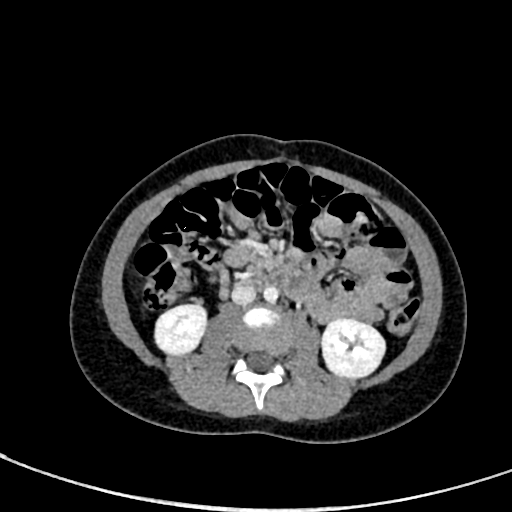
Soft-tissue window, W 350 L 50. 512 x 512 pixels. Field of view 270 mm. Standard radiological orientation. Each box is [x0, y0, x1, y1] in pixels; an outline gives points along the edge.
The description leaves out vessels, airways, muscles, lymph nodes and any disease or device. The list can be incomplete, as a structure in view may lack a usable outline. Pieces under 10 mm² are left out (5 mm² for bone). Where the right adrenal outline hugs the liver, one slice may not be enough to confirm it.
Pediatric CT, axial slice, 4 y, girl, contrast given.
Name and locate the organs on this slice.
Large bowel: outline 147,243 165,246 181,266 192,269 196,275 195,289 180,301 159,312 151,311 144,306 142,292 145,281 133,266 135,252 140,246; [386, 296, 421, 337]
Small bowel: outline 273,161 307,168 359,192 384,219 401,229 408,245 403,265 414,277 414,282 409,297 391,307 381,322 371,324 339,315 324,325 316,323 300,301 290,299 283,292 287,276 280,269 261,275 232,267 229,270 230,299 222,302 217,295 220,285 210,282 209,272 192,259 181,263 167,245 148,236 148,223 180,193 203,182 with a hole 224,213 243,234 256,240 263,238 253,222 258,217 269,229 288,227 292,233 288,248 276,256 267,257 247,245 231,246 220,252 197,243 195,239 199,232 212,238 221,235 with a hole 313,223 320,234 342,241 342,247 335,255 326,256 315,246 309,232 with a hole 337,267 354,271 362,278 333,280 331,288 335,295 327,300 319,281 327,271
Right kidney: [154, 304, 206, 356]
Vertebral canal: [247, 352, 272, 371]
Duodenum: [264, 271, 285, 285]
Left kidney: outline 338,318 348,318 367,324 382,337 385,344 383,356 376,369 370,374 361,378 344,378 333,373 327,366 322,351 322,338 326,327
Bone: outline 239,360 243,361 245,364 245,369 247,371 258,375 273,373 276,366 279,366 283,371 280,374 281,381 270,386 264,394 261,408 257,406 250,387 247,384 236,379 237,373 234,371 234,369; [245, 308, 271, 325]
Body surface (skin): outline 232,134 318,140 339,146 392,174 438,222 463,279 467,312 465,340 459,364 446,389 428,409 411,421 374,437 344,443 305,443 253,433 188,433 154,425 123,411 103,397 82,372 70,338 70,302 80,263 97,229 122,196 158,166 193,146